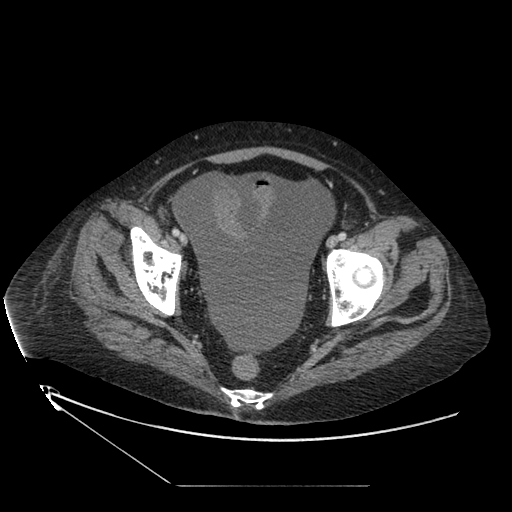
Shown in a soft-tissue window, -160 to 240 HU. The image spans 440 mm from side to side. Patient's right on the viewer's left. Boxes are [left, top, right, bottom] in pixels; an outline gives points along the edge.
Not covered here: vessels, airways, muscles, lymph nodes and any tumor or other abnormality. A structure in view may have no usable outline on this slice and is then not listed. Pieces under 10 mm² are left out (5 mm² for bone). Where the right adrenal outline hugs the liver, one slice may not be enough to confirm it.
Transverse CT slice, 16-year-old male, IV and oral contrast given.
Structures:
Small intestine at outline 258,176 268,178 275,191 273,205 266,219 257,230 244,237 234,238 223,234 218,229 214,219 214,187 224,180 236,186 241,202 235,216 235,221 239,225 244,226 248,225 255,216 250,184. Rectum: outline 239,355 250,355 255,358 258,362 259,373 254,378 250,380 242,380 239,379 232,371 232,362. Left femoral head at outline 364,270 367,270 370,276 368,281 361,282 358,280 357,275 359,272. Other bones: outline 134,226 140,227 158,246 181,257 176,283 175,307 171,315 164,314 152,306 137,284 130,236 131,229; outline 222,388 227,390 250,389 262,394 270,393 272,395 262,402 263,407 260,409 258,409 255,406 257,403 256,401 247,403 239,398 237,400 240,404 237,407 234,407 230,402 231,398 221,389; outline 339,249 362,252 376,257 381,264 383,284 380,296 363,317 333,326 331,324 332,295 326,262 328,255 with a hole 365,264 375,270 379,279 374,287 361,290 351,282 351,273 358,266. Skin surface at outline 238,120 285,122 321,130 348,143 373,162 437,227 467,266 485,303 490,330 485,347 453,374 393,403 346,419 290,427 261,427 192,413 129,393 65,365 26,357 14,337 4,306 4,294 19,267 39,243 87,196 167,143 203,126.